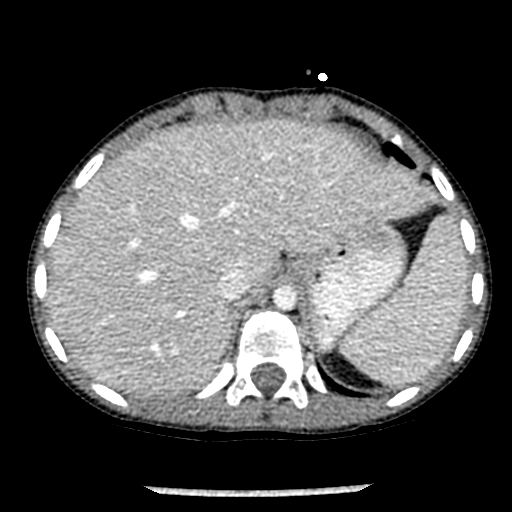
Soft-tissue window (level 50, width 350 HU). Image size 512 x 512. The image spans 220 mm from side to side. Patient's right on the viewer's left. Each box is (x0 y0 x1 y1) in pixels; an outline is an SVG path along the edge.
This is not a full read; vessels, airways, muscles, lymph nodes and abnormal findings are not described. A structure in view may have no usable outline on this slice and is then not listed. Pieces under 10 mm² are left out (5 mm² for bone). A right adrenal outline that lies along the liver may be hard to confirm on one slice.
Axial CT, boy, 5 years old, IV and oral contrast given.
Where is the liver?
Outline M268 119L318 123L354 136L410 170L418 179L428 204L400 217L357 221L317 247L278 249L263 273L235 304L227 350L211 377L196 389L167 395H138L86 371L62 344L50 306V277L56 245L81 194L119 154L150 134L186 124Z.
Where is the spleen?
Outline M440 216L455 219L463 254L464 294L454 334L439 361L421 377L405 383L378 379L342 352V339L402 287L432 223Z.
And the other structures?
Spinal canal: outline M266 364L272 365L280 369L284 373V378L282 382L273 389L267 391L260 388L254 379L255 369L259 366Z
Left lung: (398 155 409 164)
Esophagus: (285 255 307 281)
Stomach: outline M366 225L392 228L402 236L407 247L405 267L391 293L354 319L339 335L334 347L318 351L312 341L306 315L304 291L309 269L325 248Z
Large intestine: outline M441 202L445 203L449 210L446 212H439L433 217L427 227L421 245L408 268L411 254L410 242L403 233L390 224L394 221L416 214L436 203Z
Bones: (35 264 46 297); (43 213 60 246); (45 328 66 361); (75 154 103 187); (92 384 126 406); (198 363 233 397); outline M266 311L284 315L295 327L303 365L299 380L307 399L303 407H298L288 396L275 397L287 375L281 366L272 361L256 364L249 373L252 383L260 393L259 396L246 394L235 405L230 404L226 397L228 389L238 375L236 362L244 325L254 314Z; (306 366 325 392); (388 387 418 405); (392 135 401 144); (432 168 453 200); (453 330 472 360); (460 219 475 252); (472 273 483 303)
Skin surface: outline M311 83L337 86L396 116L435 153L465 192L485 237L492 277L489 316L481 341L468 364L440 392L401 417L325 435L179 431L121 420L89 405L58 377L47 362L36 340L28 310L26 274L31 243L42 214L60 184L108 132L159 100L203 87L282 88Z